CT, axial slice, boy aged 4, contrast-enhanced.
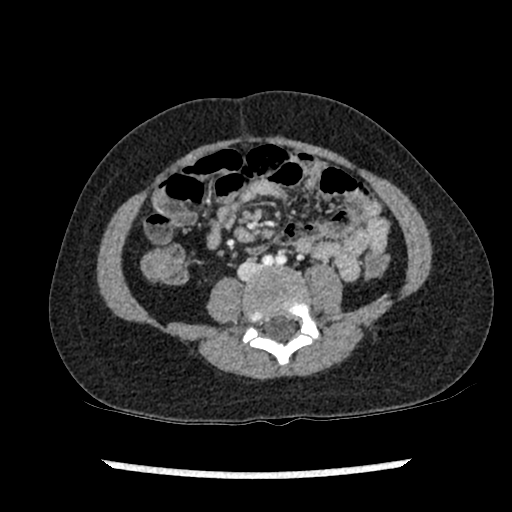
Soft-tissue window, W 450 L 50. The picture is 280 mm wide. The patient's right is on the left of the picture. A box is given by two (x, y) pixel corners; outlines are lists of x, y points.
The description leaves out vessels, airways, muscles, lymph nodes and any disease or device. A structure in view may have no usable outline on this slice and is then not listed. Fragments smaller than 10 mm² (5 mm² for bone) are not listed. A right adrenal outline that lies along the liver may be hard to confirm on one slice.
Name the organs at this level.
Large intestine and small intestine.
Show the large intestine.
At (138, 242)-(189, 285); (362, 252)-(391, 281).
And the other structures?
Small intestine: outline (260, 143) (278, 144) (325, 158) (358, 177) (378, 196) (383, 206) (381, 214) (391, 225) (386, 247) (383, 251) (365, 250) (358, 257) (360, 274) (355, 280) (345, 282) (332, 263) (302, 254) (288, 245) (273, 244) (252, 256) (244, 252) (248, 245) (260, 245) (271, 240) (291, 220) (312, 221) (342, 206) (339, 201) (324, 200) (314, 190) (304, 187) (296, 187) (285, 198) (256, 195) (247, 200) (239, 208) (231, 230) (221, 229) (221, 243) (213, 250) (206, 246) (205, 240) (209, 222) (216, 216) (219, 203) (204, 206) (193, 225) (176, 227) (167, 243) (155, 245) (147, 239) (142, 218) (151, 208) (150, 195) (162, 178) (221, 148) (243, 150)
Bones: outline (294, 303) (304, 304) (307, 307) (308, 315) (315, 324) (318, 336) (313, 338) (311, 343) (293, 351) (288, 357) (288, 361) (286, 363) (281, 364) (272, 353) (261, 348) (253, 347) (248, 341) (245, 342) (243, 340) (246, 332) (252, 328) (257, 332) (259, 337) (267, 338) (285, 346) (302, 332) (302, 318) (289, 310)
Skin surface: outline (277, 90) (330, 98) (366, 115) (400, 142) (457, 204) (479, 238) (492, 279) (491, 320) (479, 353) (467, 371) (439, 395) (407, 409) (361, 417) (278, 419) (233, 425) (186, 424) (137, 417) (100, 403) (76, 382) (65, 366) (54, 343) (49, 320) (50, 288) (56, 261) (70, 217) (86, 182) (121, 138) (164, 110) (197, 99)